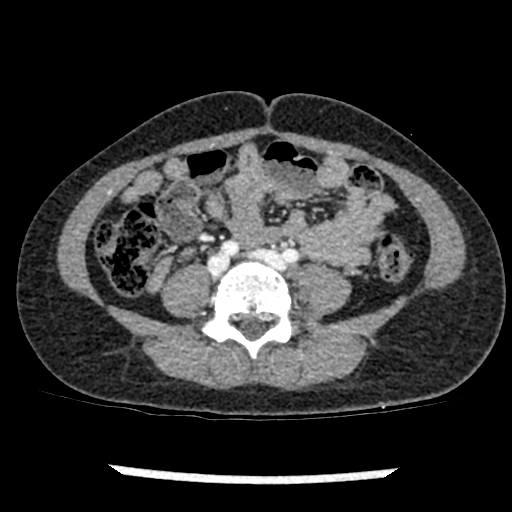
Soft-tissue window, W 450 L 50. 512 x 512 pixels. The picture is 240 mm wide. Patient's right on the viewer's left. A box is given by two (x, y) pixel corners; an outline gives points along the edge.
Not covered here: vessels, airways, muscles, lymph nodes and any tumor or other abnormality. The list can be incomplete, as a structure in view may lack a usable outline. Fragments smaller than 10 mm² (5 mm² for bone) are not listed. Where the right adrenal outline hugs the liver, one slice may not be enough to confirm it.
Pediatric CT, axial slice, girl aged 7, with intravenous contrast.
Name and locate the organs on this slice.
Small intestine: outline (277, 138) (290, 140) (314, 158) (342, 156) (351, 165) (364, 163) (380, 172) (384, 181) (382, 192) (393, 197) (395, 202) (369, 247) (371, 259) (367, 265) (355, 270) (319, 265) (307, 258) (292, 236) (242, 249) (218, 220) (198, 206) (193, 211) (203, 221) (201, 232) (189, 241) (177, 242) (161, 225) (152, 195) (143, 195) (128, 205) (119, 200) (139, 172) (158, 171) (170, 158) (181, 160) (187, 154) (215, 148) (223, 148) (235, 155) (238, 145) (244, 141) (252, 141) (260, 150) with a hole (323, 190) (346, 193) (344, 203) (333, 216) (311, 223) (304, 211) (297, 207) (278, 226) (264, 222) (267, 202) (305, 199); 45.0 cm². Large intestine: outline (146, 201) (153, 204) (161, 231) (161, 242) (148, 263) (149, 273) (152, 273) (162, 259) (172, 255) (173, 260) (155, 295) (144, 289) (138, 297) (124, 297) (115, 291) (100, 267) (94, 248) (94, 233) (100, 221) (111, 220) (116, 223) (126, 210); outline (388, 231) (395, 233) (401, 239) (406, 250) (413, 253) (412, 266) (405, 277) (399, 282) (385, 281) (379, 273) (376, 246) (379, 237) (384, 232); 14.4 cm². Bones at outline (247, 262) (258, 262) (273, 268) (285, 283) (290, 299) (287, 312) (291, 327) (289, 338) (286, 341) (265, 342) (254, 356) (238, 341) (231, 338) (218, 341) (203, 330) (215, 315) (213, 298) (221, 281) (233, 268) with a hole (240, 311) (274, 312) (281, 320) (261, 337) (251, 341) (227, 321) (231, 313). Skin surface: outline (226, 91) (268, 97) (313, 94) (355, 106) (412, 141) (473, 198) (487, 219) (499, 248) (507, 281) (507, 304) (490, 351) (465, 381) (431, 399) (367, 411) (325, 415) (222, 415) (97, 399) (70, 388) (43, 364) (22, 327) (16, 296) (21, 248) (43, 202) (79, 166) (143, 122) (186, 100).